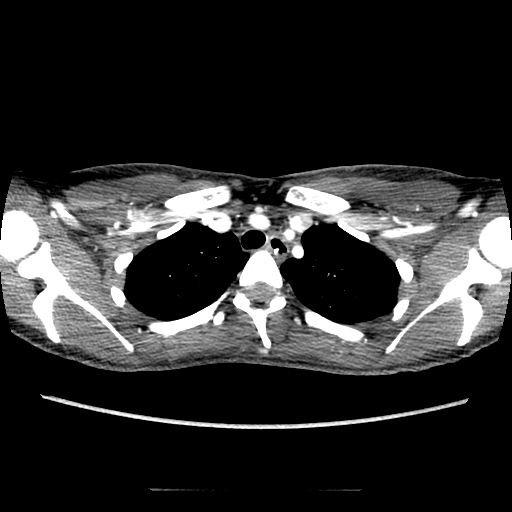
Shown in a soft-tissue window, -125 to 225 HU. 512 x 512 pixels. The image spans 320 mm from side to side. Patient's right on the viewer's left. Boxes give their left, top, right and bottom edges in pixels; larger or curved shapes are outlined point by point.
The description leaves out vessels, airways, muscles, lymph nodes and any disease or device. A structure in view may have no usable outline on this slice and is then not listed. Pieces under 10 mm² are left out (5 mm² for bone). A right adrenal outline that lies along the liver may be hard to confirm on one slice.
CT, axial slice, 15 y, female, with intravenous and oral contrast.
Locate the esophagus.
At left=266, top=235, right=288, bottom=258.
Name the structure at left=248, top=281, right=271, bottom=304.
Spinal canal.
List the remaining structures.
Right lung: outline (192, 221) (217, 232) (225, 232) (237, 242) (247, 261) (225, 292) (190, 315) (174, 320) (155, 320) (140, 314) (128, 303) (123, 291) (127, 267) (142, 247) (166, 238)
Left lung: outline (323, 225) (336, 226) (393, 264) (399, 279) (395, 302) (388, 311) (369, 319) (338, 320) (314, 310) (298, 297) (280, 269) (287, 260) (304, 257) (304, 233) (313, 226)
Bones: outline (13, 210) (24, 212) (37, 226) (38, 241) (33, 251) (37, 251) (46, 242) (50, 247) (52, 263) (68, 285) (105, 318) (131, 345) (131, 349) (128, 349) (97, 317) (60, 294) (52, 302) (52, 320) (59, 339) (54, 341) (48, 336) (42, 321) (32, 307) (36, 297) (45, 289) (46, 283) (40, 277) (23, 277) (18, 272) (20, 260) (11, 261) (1, 255) (2, 222) (5, 214); left=111, top=287, right=124, bottom=305; left=114, top=252, right=132, bottom=272; outline (216, 302) (217, 304) (213, 312) (215, 314) (221, 313) (223, 315) (223, 318) (219, 323) (215, 323) (212, 319) (209, 319) (204, 323) (178, 331) (170, 335) (158, 333) (153, 331) (150, 327) (153, 323) (170, 322) (190, 316); left=158, top=220, right=183, bottom=237; left=166, top=186, right=228, bottom=214; outline (237, 294) (244, 295) (249, 301) (250, 307) (255, 310) (267, 309) (271, 301) (277, 296) (281, 296) (284, 299) (285, 304) (280, 309) (270, 312) (266, 316) (265, 332) (269, 339) (269, 345) (267, 347) (262, 341) (251, 316) (234, 304) (234, 298); left=240, top=250, right=281, bottom=287; left=287, top=186, right=348, bottom=214; outline (308, 312) (313, 312) (336, 324) (357, 330) (361, 333) (361, 337) (357, 340) (348, 340) (333, 333) (310, 325) (306, 320) (306, 314); left=341, top=224, right=368, bottom=240; outline (499, 217) (505, 217) (509, 222) (510, 267) (500, 269) (501, 278) (497, 283) (475, 282) (467, 288) (467, 293) (479, 303) (482, 312) (469, 339) (463, 344) (458, 343) (464, 318) (461, 301) (454, 298) (425, 313) (404, 332) (389, 351) (388, 347) (401, 331) (439, 297) (449, 281) (465, 269) (470, 249) (475, 249) (482, 258) (484, 257) (479, 245) (480, 234) (488, 223); left=394, top=300, right=407, bottom=319; left=396, top=259, right=412, bottom=281
Skin surface: outline (128, 162) (173, 164) (252, 176) (276, 176) (353, 164) (400, 164) (491, 178) (501, 188) (510, 212) (511, 228) (510, 298) (499, 332) (489, 345) (462, 360) (426, 371) (384, 377) (339, 375) (250, 363) (214, 363) (129, 373) (97, 369) (47, 353) (14, 332) (1, 298) (1, 212) (12, 180) (25, 170) (67, 172)